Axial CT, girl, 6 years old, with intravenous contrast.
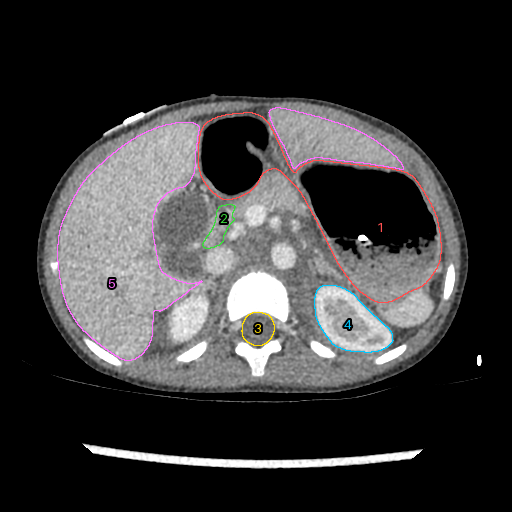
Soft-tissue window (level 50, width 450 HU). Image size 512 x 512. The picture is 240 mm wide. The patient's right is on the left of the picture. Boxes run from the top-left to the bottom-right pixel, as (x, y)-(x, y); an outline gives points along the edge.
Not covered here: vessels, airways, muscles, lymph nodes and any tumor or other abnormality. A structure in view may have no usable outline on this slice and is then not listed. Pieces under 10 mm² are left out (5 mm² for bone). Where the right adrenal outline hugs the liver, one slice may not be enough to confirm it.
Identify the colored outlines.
1: stomach
2: duodenum
3: vertebral canal
4: left kidney
5: liver
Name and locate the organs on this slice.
Liver: outline (175, 122) (193, 122) (199, 126) (194, 173) (185, 186) (168, 192) (157, 204) (152, 220) (153, 238) (158, 263) (164, 273) (187, 283) (202, 281) (166, 308) (153, 312) (149, 345) (135, 359) (124, 360) (92, 339) (70, 313) (59, 278) (59, 230) (78, 188) (99, 164) (136, 136); outline (275, 107) (319, 116) (354, 128) (388, 149) (401, 162) (403, 169) (321, 157) (308, 159) (293, 168) (270, 120) (268, 112)
Gallbladder: outline (181, 189) (194, 189) (202, 193) (211, 204) (214, 216) (209, 230) (199, 245) (204, 274) (192, 281) (175, 277) (163, 268) (155, 235) (155, 219) (161, 203) (171, 193)
Right kidney: (167, 292)-(210, 344)
Right adrenal: (192, 276)-(216, 294)
Stomach: outline (243, 112) (258, 114) (269, 123) (294, 172) (307, 162) (323, 160) (392, 168) (412, 175) (433, 207) (440, 232) (440, 260) (426, 283) (388, 302) (374, 301) (360, 292) (337, 263) (301, 193) (275, 168) (264, 172) (257, 184) (239, 197) (222, 199) (213, 193) (203, 181) (198, 167) (200, 131) (212, 118)
Duodenum: outline (226, 204) (232, 204) (235, 206) (232, 213) (234, 220) (227, 228) (223, 236) (223, 241) (219, 245) (214, 247) (203, 247) (202, 243) (214, 224) (216, 211) (218, 207)
Pancreas: outline (271, 170) (279, 172) (295, 188) (309, 211) (310, 214) (308, 218) (302, 218) (287, 210) (269, 211) (266, 206) (260, 202) (255, 202) (249, 205) (243, 212) (241, 218) (239, 219) (234, 216) (234, 212) (243, 199) (259, 184) (263, 175)
Vertebral canal: (241, 312)-(274, 345)
Left adrenal: (313, 256)-(341, 279)
Left kidney: outline (322, 285) (340, 286) (353, 293) (389, 328) (392, 333) (392, 342) (381, 350) (371, 352) (345, 350) (332, 344) (315, 316) (314, 297) (316, 290)
Spleen: (380, 290)-(432, 327)
Bone: (87, 341)-(119, 365); (178, 342)-(205, 361); (228, 272)-(288, 321); outline (273, 340) (279, 343) (280, 348) (268, 356) (263, 368) (263, 372) (260, 375) (255, 375) (252, 372) (252, 369) (248, 361) (243, 356) (237, 353) (236, 347) (243, 342) (253, 348) (258, 349); (311, 342)-(333, 357); (376, 346)-(404, 363); (444, 266)-(454, 297)
Body surface (skin): outline (205, 96) (293, 97) (331, 102) (393, 126) (425, 153) (445, 181) (459, 212) (467, 248) (467, 272) (452, 321) (424, 357) (396, 375) (348, 391) (198, 394) (154, 390) (115, 379) (90, 366) (70, 347) (48, 312) (37, 267) (40, 227) (58, 182) (73, 161) (101, 136) (111, 134) (167, 104)